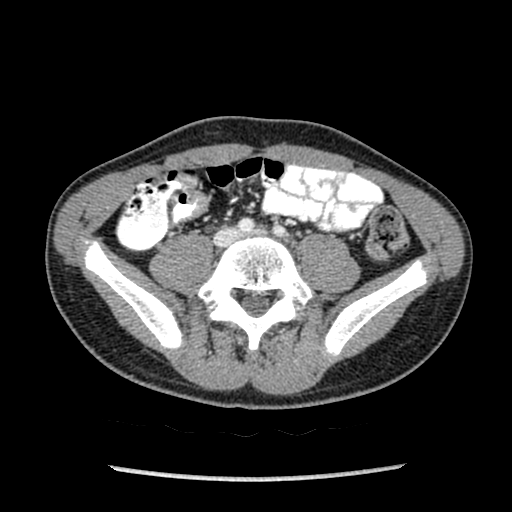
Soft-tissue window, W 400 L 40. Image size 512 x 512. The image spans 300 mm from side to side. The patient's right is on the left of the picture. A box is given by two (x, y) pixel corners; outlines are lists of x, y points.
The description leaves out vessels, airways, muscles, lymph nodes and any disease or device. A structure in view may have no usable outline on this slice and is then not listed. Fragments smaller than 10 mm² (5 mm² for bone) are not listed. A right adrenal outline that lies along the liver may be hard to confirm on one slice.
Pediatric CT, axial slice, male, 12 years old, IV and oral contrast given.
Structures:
Small intestine: outline (195, 189) (202, 190) (206, 194) (208, 201) (207, 211) (192, 221) (181, 223) (175, 227) (170, 227) (168, 207) (171, 197) (175, 193); outline (255, 155) (298, 166) (353, 172) (378, 186) (384, 193) (384, 201) (370, 210) (360, 227) (328, 232) (290, 217) (265, 214) (260, 206) (265, 188) (258, 174) (236, 181) (228, 191) (215, 187) (206, 177) (207, 165) (233, 164). Large intestine at outline (173, 168) (197, 175) (198, 184) (171, 195) (167, 204) (167, 231) (151, 248) (134, 250) (124, 247) (116, 237) (116, 221) (120, 208) (135, 193) (135, 184) (138, 181); outline (387, 204) (393, 206) (401, 214) (407, 231) (409, 244) (407, 248) (394, 259) (386, 262) (377, 262) (368, 255) (365, 241) (370, 233) (369, 219) (372, 211) (378, 206). The bones are at outline (94, 242) (98, 244) (105, 256) (122, 275) (158, 299) (171, 312) (181, 334) (181, 342) (177, 347) (163, 346) (136, 311) (107, 282) (86, 267) (86, 252); outline (257, 237) (269, 238) (287, 250) (311, 297) (304, 303) (295, 297) (291, 301) (295, 315) (286, 321) (273, 323) (262, 333) (257, 347) (250, 349) (246, 331) (230, 320) (213, 319) (210, 314) (216, 307) (210, 306) (215, 301) (205, 301) (198, 292) (233, 243) with a hole (232, 287) (255, 290) (279, 288) (284, 292) (284, 297) (265, 314) (255, 318) (249, 316) (229, 295); outline (416, 261) (421, 263) (421, 268) (425, 272) (425, 283) (400, 296) (374, 314) (346, 341) (339, 353) (334, 354) (327, 351) (325, 345) (326, 336) (340, 313) (355, 301) (391, 283). The skin surface is at outline (217, 116) (285, 118) (330, 126) (412, 171) (455, 206) (471, 238) (469, 287) (450, 332) (435, 352) (415, 370) (386, 387) (333, 403) (293, 409) (220, 407) (171, 396) (134, 383) (102, 364) (77, 339) (54, 303) (46, 276) (46, 231) (57, 200) (74, 180) (88, 170) (180, 126).